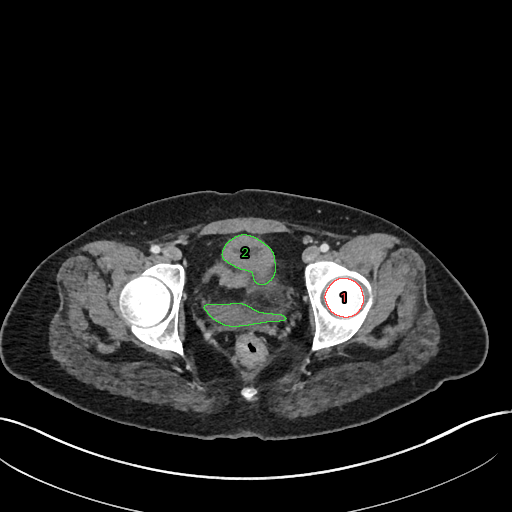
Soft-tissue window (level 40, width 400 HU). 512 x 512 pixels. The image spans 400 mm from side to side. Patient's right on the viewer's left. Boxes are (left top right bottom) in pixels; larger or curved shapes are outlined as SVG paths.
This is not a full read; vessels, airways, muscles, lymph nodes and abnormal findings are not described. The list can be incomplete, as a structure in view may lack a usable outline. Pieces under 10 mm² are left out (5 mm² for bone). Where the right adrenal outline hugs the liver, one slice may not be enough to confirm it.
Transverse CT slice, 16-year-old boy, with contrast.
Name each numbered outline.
1: left femoral head
2: urinary bladder
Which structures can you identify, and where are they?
| Organ or tissue | Where |
|---|---|
| Right femoral head | outline M139 277H150L157 280L165 287L169 295V304L166 312L157 323L149 326H141L131 322L125 317L119 307L122 289L128 283Z; about 12.1 cm² on this slice |
| Large intestine | outline M217 262H222L232 270L248 272L251 275V281L249 285L242 288H230L224 285H220L218 282L220 277L215 273L211 276L207 283H203L201 281L203 275L212 265Z; about 5.0 cm² on this slice |
| Urinary bladder | outline M230 303H242L259 312L281 314L286 318L279 321H267L248 325L229 326L224 325L213 319L203 307L206 304Z; outline M241 234L257 238L267 245L273 252L275 272L271 280L267 283H256L250 271L235 267L223 259L221 254L225 244L235 236Z; about 18.6 cm² on this slice |
| Rectum | outline M242 334H252L256 336L265 346L267 350V356L259 364L247 367L238 360L235 352V341Z; about 5.3 cm² on this slice |
| Left femoral head | outline M338 278L351 279L355 281L361 288L363 295V303L359 311L352 316L343 317L336 315L330 311L326 304L324 298L325 292L329 285Z; about 7.6 cm² on this slice |
| Other bones | outline M159 263L180 265L184 272V282L177 309V334L181 342V353L160 349L147 344L132 331V326L134 324L141 327H149L163 322L172 310L174 295L170 288L157 279L143 274L148 268Z; (244 390 251 397); outline M320 261H331L350 271L357 272L367 280L370 286L369 290L362 282L349 275L329 280L320 292L319 301L331 316L340 320L352 317L365 307L370 298L371 304L361 325L349 338L327 347L313 349L316 326L314 310L306 285L305 270L310 264Z |
| Outer skin contour | outline M251 188L319 198L358 208L388 220L418 240L455 277L477 307L487 331V352L481 365L473 372L451 379L416 401L364 425L287 441L257 437L195 439L124 425L83 411L13 375L1 365V320L28 277L53 252L93 226L149 202L203 190L230 193Z |